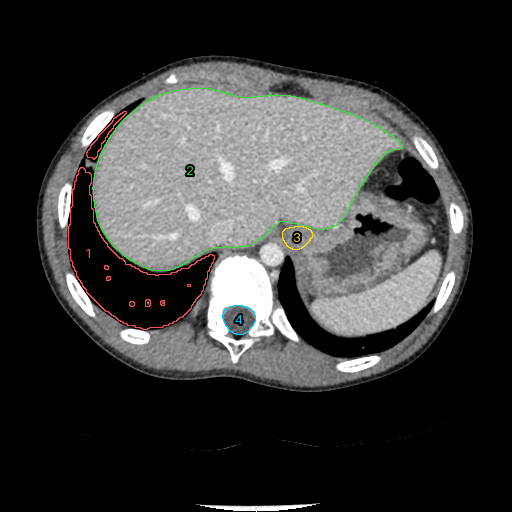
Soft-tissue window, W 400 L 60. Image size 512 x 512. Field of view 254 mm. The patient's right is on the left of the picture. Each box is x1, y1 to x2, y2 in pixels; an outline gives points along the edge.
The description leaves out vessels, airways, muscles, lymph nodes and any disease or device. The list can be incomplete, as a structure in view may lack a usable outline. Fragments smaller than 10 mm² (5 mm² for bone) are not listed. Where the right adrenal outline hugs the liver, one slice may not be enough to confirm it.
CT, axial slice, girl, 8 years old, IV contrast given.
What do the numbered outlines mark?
1: right lung
2: liver
3: esophagus
4: spinal canal
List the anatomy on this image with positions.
[{"structure": "spinal canal", "location": ["x1=222 y1=305 x2=255 y2=334"]},
{"structure": "right lung", "location": ["outline [80, 167, 91, 174, 89, 193, 93, 221, 107, 245, 126, 264, 148, 274, 169, 274, 187, 268, 209, 254, 214, 255, 201, 294, 176, 321, 147, 329, 127, 325, 105, 311, 82, 286, 68, 248, 72, 189]", "outline [123, 111, 126, 111, 126, 113, 108, 133, 105, 140, 101, 144, 101, 148, 97, 152, 97, 156, 94, 159, 91, 157, 87, 157, 86, 152, 90, 145, 112, 121, 113, 118]"]},
{"structure": "left lung", "location": ["outline [287, 260, 290, 260, 295, 290, 307, 315, 320, 329, 336, 338, 355, 341, 390, 330, 395, 332, 398, 327, 409, 322, 422, 311, 424, 310, 425, 313, 422, 319, 403, 338, 386, 349, 358, 355, 333, 355, 307, 341, 294, 328, 286, 314, 278, 292, 278, 281]"]},
{"structure": "esophagus", "location": ["x1=282 y1=226 x2=312 y2=249"]},
{"structure": "liver", "location": ["outline [188, 88, 210, 88, 242, 97, 277, 94, 304, 98, 375, 124, 397, 139, 402, 148, 387, 152, 376, 163, 343, 218, 332, 227, 317, 229, 280, 221, 249, 245, 215, 247, 173, 269, 151, 270, 124, 256, 102, 231, 93, 200, 94, 173, 104, 145, 127, 115, 160, 94]"]},
{"structure": "spleen", "location": ["outline [432, 249, 440, 255, 437, 279, 420, 307, 396, 325, 379, 331, 345, 335, 327, 328, 312, 313, 311, 304, 315, 299, 340, 297, 367, 290]"]},
{"structure": "stomach", "location": ["outline [360, 192, 369, 192, 388, 206, 423, 219, 429, 227, 427, 243, 407, 263, 370, 287, 335, 296, 313, 297, 304, 288, 296, 253, 310, 243, 314, 232, 338, 228, 346, 220]"]},
{"structure": "large intestine", "location": ["x1=381 y1=154 x2=442 y2=206"]},
{"structure": "skeleton", "location": ["x1=57 y1=184 x2=70 y2=226", "outline [68, 274, 74, 277, 89, 299, 94, 315, 92, 316, 86, 313, 73, 298, 67, 285, 66, 276]", "outline [107, 111, 112, 112, 113, 114, 109, 121, 88, 144, 84, 145, 82, 143, 82, 138, 86, 128, 97, 116]", "x1=121 y1=329 x2=149 y2=344", "outline [236, 255, 258, 262, 269, 278, 272, 307, 268, 319, 273, 331, 269, 335, 251, 336, 249, 331, 256, 319, 255, 313, 239, 304, 225, 307, 222, 310, 222, 318, 228, 330, 225, 336, 236, 341, 252, 340, 250, 346, 234, 362, 227, 347, 211, 336, 208, 311, 213, 297, 214, 272, 223, 260]", "x1=272 y1=308 x2=297 y2=340", "x1=337 y1=356 x2=379 y2=372", "outline [416, 136, 419, 136, 427, 141, 428, 145, 435, 154, 437, 160, 436, 167, 431, 167, 422, 157, 414, 145, 413, 139]", "x1=434 y1=272 x2=454 y2=311", "x1=449 y1=204 x2=463 y2=232"]},
{"structure": "outer skin contour", "location": ["outline [214, 55, 252, 58, 371, 84, 406, 105, 437, 140, 467, 196, 472, 218, 471, 258, 463, 289, 447, 321, 429, 346, 405, 366, 370, 381, 324, 391, 287, 390, 232, 377, 161, 378, 138, 371, 106, 352, 76, 324, 57, 299, 42, 265, 36, 215, 42, 181, 58, 149, 77, 124, 115, 92, 172, 62]"]}]